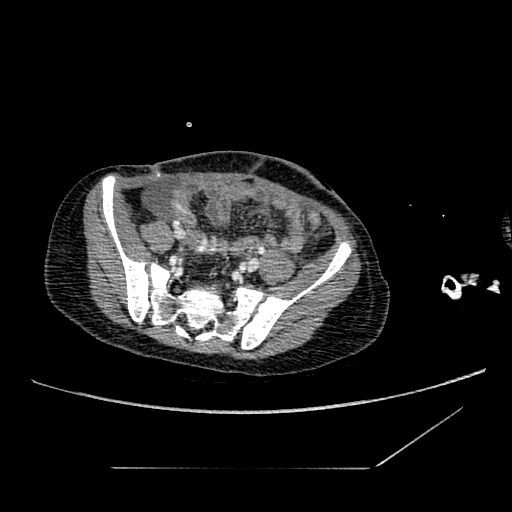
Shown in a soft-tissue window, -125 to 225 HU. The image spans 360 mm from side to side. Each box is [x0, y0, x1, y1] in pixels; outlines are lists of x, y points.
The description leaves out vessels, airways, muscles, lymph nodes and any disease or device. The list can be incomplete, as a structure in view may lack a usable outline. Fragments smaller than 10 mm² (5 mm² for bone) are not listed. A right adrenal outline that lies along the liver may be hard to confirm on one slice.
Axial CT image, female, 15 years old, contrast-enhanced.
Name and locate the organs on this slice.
Small bowel: outline 192,178 234,179 279,188 311,205 318,212 320,223 296,253 264,243 256,243 241,253 200,253 187,245 184,228 171,204 174,189 182,180
Bone: outline 108,176 111,176 114,179 112,215 115,231 122,251 125,256 132,261 143,262 144,271 148,275 147,300 149,305 141,321 135,321 129,312 124,266 116,243 105,220 102,182; outline 153,263 163,268 169,273 169,277 165,284 165,292 168,295 164,294 159,298 160,296 156,294 153,299 158,306 157,309 158,315 160,317 159,319 166,322 164,324 155,324 152,320 154,309 152,305 151,296 152,291 155,288 152,284 150,268; [162, 306, 165, 310]; [176, 326, 188, 337]; outline 192,290 203,291 217,296 218,300 222,304 220,308 212,308 213,315 217,321 217,325 216,321 213,318 210,318 201,327 197,328 190,325 191,323 189,321 188,315 184,311 178,312 178,310 185,306 182,302 189,303 191,301 189,299 181,299 179,296 with a hole 190,313 199,314 206,316 208,318 198,324 191,319 192,317 189,315; outline 239,285 242,285 248,289 261,292 262,296 243,325 236,330 232,339 222,342 217,335 213,335 206,340 196,339 197,336 203,333 212,332 214,330 217,334 221,334 223,332 220,324 227,316 226,313 233,312 238,306 238,300 232,297 231,294 235,287; outline 344,242 349,246 351,251 339,269 291,303 280,314 267,335 256,346 244,349 242,347 243,330 258,312 259,306 270,296 282,300 291,300 306,290 324,274 338,248
Body surface (skin): outline 220,150 274,156 308,168 361,221 373,244 389,293 383,327 364,349 323,367 290,375 250,377 219,373 136,355 104,343 54,306 44,280 46,249 56,212 76,183 108,166 153,164